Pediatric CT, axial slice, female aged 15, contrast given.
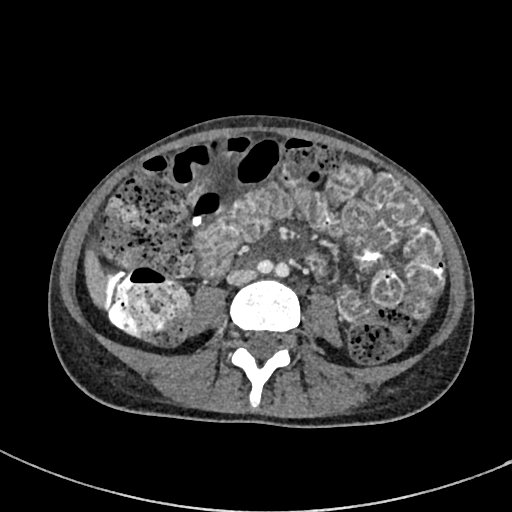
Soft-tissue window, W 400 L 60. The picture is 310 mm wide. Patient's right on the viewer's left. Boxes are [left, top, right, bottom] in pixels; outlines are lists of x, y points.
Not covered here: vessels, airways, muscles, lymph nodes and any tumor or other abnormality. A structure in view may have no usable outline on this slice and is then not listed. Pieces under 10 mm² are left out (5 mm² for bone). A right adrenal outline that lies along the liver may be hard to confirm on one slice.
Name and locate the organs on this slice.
Liver: [84, 251, 104, 304]. Large intestine: outline 158,153 167,156 169,181 187,206 188,236 195,256 195,266 189,276 175,279 192,301 194,316 184,342 174,348 159,347 127,333 114,325 102,308 106,298 105,275 114,265 105,261 99,252 100,215 122,180 146,158; [282, 137, 345, 173]; outline 401,301 407,312 423,323 419,334 400,352 381,363 372,366 358,363 350,355 348,348 350,326 357,320 371,314 377,306 393,307. Small intestine at outline 239,134 248,134 253,140 269,136 278,141 282,158 297,175 312,170 331,173 345,161 350,161 380,168 400,180 429,215 444,257 444,286 427,318 413,315 401,299 394,305 376,304 369,313 353,320 346,319 337,307 336,294 313,280 305,257 314,247 321,248 349,284 356,278 356,271 335,240 299,218 280,219 261,239 242,242 229,272 223,278 211,280 197,275 198,257 191,238 190,208 171,181 172,154 185,146. Bones at outline 265,280 282,284 295,294 300,312 299,323 295,327 285,331 244,329 233,321 230,308 235,296 246,286; outline 241,347 244,348 253,357 258,369 262,368 266,362 276,352 280,350 287,350 289,356 289,362 284,366 278,366 264,382 259,402 255,406 253,406 250,401 250,393 252,390 251,381 245,371 240,366 233,363 231,359 235,351. Skin surface at outline 245,114 308,120 356,138 411,174 434,197 451,221 471,273 473,329 461,370 448,389 427,407 386,423 344,427 303,428 198,421 131,413 109,407 80,389 63,368 50,334 48,286 56,249 80,205 118,165 166,136 206,120.